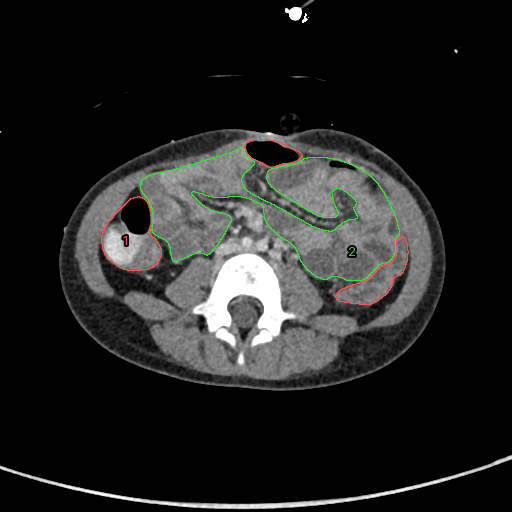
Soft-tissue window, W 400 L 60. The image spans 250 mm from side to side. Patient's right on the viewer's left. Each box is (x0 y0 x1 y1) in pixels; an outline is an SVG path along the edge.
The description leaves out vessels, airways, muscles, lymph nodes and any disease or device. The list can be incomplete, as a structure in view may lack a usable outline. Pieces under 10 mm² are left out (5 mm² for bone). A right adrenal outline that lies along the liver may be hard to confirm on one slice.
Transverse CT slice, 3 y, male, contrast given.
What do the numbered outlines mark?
1: large intestine
2: small intestine
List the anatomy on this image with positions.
The large intestine is at outline M137 196L144 198L149 205L151 211L149 232L158 242L161 256L153 267L127 270L117 266L106 257L102 249L101 236L107 222L113 215L130 198Z; (244 139 302 167); outline M401 236L405 238L407 243V261L403 272L393 279L391 287L385 295L371 304L350 303L336 299L335 295L340 289L366 280L380 266L388 264L396 254V240Z; 14.8 cm². Small intestine at outline M242 146L245 154L254 161L241 178L244 187L323 230L331 231L342 222L356 218L355 200L337 188L332 197L338 214L335 217L318 216L271 187L266 179L267 171L307 157H327L347 162L368 173L384 192L397 220L399 235L395 239L392 258L362 280H346L337 276L322 279L306 269L295 248L268 226L259 203L240 196L212 197L193 191L191 193L203 205L229 215L231 221L209 254L199 252L173 261L168 243L151 230L153 214L140 189L141 180L150 174L180 168Z; 44.4 cm². Bones at outline M240 254H254L272 269L279 286L281 309L288 314L281 322L278 333L262 343H253L260 332L258 321L264 310L261 301L253 295H236L227 304L231 320L226 329L233 337V343L218 337L208 327L206 317L195 311L196 307L209 298L224 263Z; (238 355 243 363). Skin surface: outline M226 128L283 136L311 128L346 132L384 152L421 189L435 213L443 236L445 273L441 293L429 321L396 359L356 379L311 389L276 391L207 385L131 363L95 341L78 322L62 289L60 246L66 225L82 197L107 173L153 148L193 134Z.